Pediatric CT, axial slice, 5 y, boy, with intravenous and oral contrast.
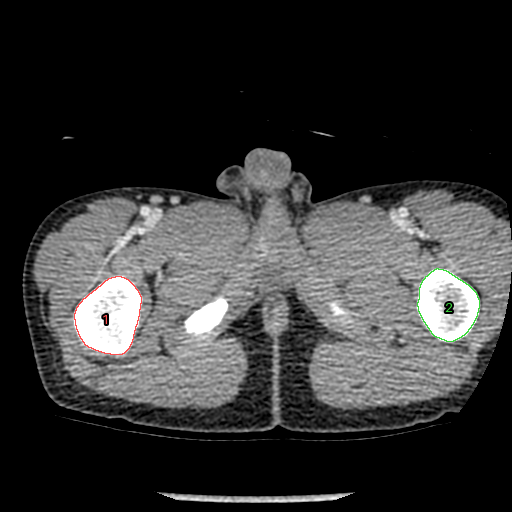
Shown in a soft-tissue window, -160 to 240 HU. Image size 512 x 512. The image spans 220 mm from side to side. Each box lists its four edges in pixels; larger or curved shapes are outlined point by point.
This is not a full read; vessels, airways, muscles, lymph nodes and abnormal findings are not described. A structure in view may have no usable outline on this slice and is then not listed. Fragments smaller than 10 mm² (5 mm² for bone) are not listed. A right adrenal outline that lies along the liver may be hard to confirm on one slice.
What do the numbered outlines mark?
1: right proximal femur
2: left proximal femur
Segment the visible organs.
[{"structure": "right proximal femur", "location": ["outline (115, 276) (128, 279) (141, 296) (133, 339) (129, 348) (122, 354) (104, 353) (85, 345) (78, 334) (74, 319) (76, 307) (82, 299) (105, 280)"]},
{"structure": "gonad (testis)", "location": ["left=217, top=172, right=228, bottom=188"]},
{"structure": "left proximal femur", "location": ["outline (436, 268) (446, 270) (468, 284) (479, 299) (479, 308) (473, 324) (464, 335) (453, 341) (446, 341) (434, 336) (418, 311) (420, 284) (425, 276)"]},
{"structure": "other bones", "location": ["outline (220, 297) (223, 298) (228, 305) (220, 321) (208, 332) (189, 332) (185, 326) (186, 320) (195, 311) (211, 302) (214, 302)"]},
{"structure": "skin surface", "location": ["outline (258, 150) (273, 150) (285, 156) (312, 188) (325, 196) (379, 184) (445, 180) (484, 188) (507, 206) (511, 229) (511, 282) (507, 300) (510, 305) (479, 379) (455, 410) (426, 423) (383, 431) (312, 434) (274, 430) (208, 434) (158, 429) (86, 415) (60, 405) (50, 396) (36, 367) (22, 293) (26, 254) (42, 221) (61, 204) (100, 190) (147, 186) (206, 191) (217, 182) (216, 176) (226, 166) (231, 167)"]}]